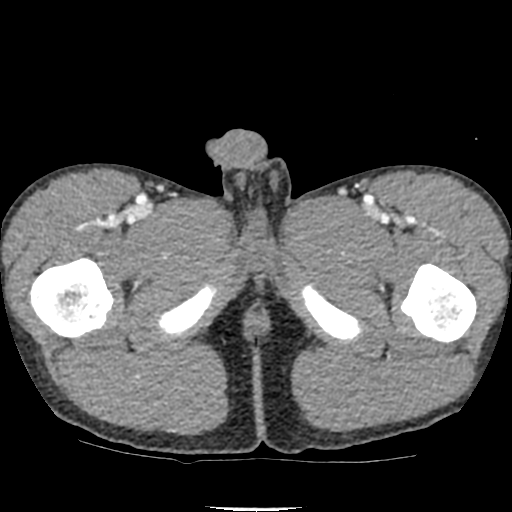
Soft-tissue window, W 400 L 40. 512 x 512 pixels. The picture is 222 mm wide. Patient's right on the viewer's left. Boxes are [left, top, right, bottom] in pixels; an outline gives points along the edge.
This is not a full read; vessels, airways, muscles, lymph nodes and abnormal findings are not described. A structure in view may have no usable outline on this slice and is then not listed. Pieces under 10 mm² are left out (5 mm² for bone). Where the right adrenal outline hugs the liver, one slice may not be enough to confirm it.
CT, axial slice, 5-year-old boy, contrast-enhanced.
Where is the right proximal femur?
Outline 81,257 89,258 98,265 114,301 101,328 78,337 65,337 54,333 37,316 29,293 41,272.
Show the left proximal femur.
Outline 425,263 445,270 463,283 475,298 476,313 473,321 464,334 454,341 443,342 420,333 412,319 400,309 416,270.
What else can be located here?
- Other bones: outline 206,286 215,291 211,297 208,306 195,323 179,333 169,333 160,326 159,321 166,312 172,310 193,297; outline 306,286 310,286 328,303 353,317 357,321 359,332 352,338 342,339 335,337 325,331 305,305 302,291
- Skin surface: outline 238,130 251,132 262,139 301,189 316,188 386,166 436,166 459,173 478,184 510,218 511,272 507,299 510,304 481,375 454,412 426,427 343,450 305,453 258,450 230,455 178,455 106,441 69,423 49,405 25,365 1,304 4,300 0,272 1,217 36,180 77,164 120,164 193,189 209,190 218,181 211,156 212,145 224,134